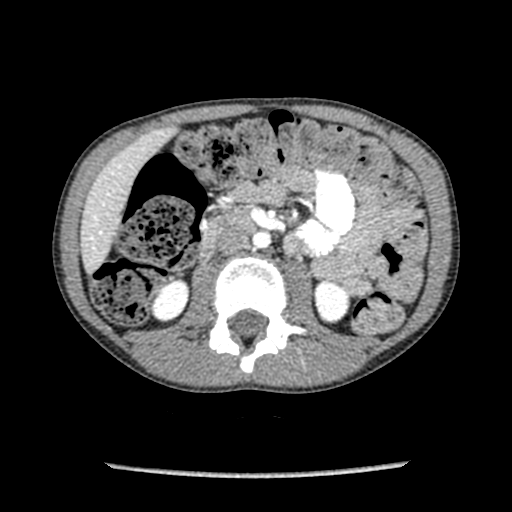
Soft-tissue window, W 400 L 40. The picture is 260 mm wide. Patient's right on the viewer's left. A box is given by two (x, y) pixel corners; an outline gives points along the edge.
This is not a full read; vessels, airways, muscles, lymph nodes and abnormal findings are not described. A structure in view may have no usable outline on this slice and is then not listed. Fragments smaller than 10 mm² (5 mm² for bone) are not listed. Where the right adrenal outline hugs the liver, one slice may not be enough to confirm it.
Axial CT image, male aged 8, with intravenous and oral contrast.
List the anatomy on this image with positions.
Liver: outline (168, 127) (177, 128) (149, 154) (135, 172) (103, 257) (93, 271) (88, 271) (83, 262) (81, 232) (83, 209) (92, 186) (109, 161) (123, 148) (151, 132)
Duodenum: outline (232, 209) (246, 209) (248, 211) (250, 219) (257, 230) (252, 232) (238, 227) (229, 227) (223, 229) (216, 238) (210, 257) (207, 260) (203, 261) (201, 259) (201, 244) (204, 231) (209, 220) (218, 212)
Small intestine: outline (290, 161) (313, 162) (342, 171) (363, 182) (387, 202) (391, 219) (377, 245) (377, 277) (361, 291) (354, 292) (337, 281) (315, 277) (304, 257) (283, 249) (282, 239) (313, 215) (313, 205) (307, 196) (294, 195) (279, 207) (247, 204) (226, 207) (210, 215) (206, 213) (206, 207) (219, 193) (250, 176)
Large intestine: outline (254, 115) (309, 116) (360, 128) (391, 145) (417, 175) (429, 204) (429, 255) (419, 297) (408, 316) (391, 334) (384, 337) (361, 336) (352, 325) (352, 317) (357, 301) (381, 276) (378, 250) (388, 232) (397, 224) (394, 205) (381, 190) (357, 173) (335, 163) (301, 156) (254, 169) (226, 183) (206, 201) (201, 209) (192, 256) (154, 287) (143, 320) (132, 324) (114, 323) (103, 317) (90, 302) (91, 277) (106, 260) (129, 192) (145, 162) (180, 132)
Right kidney: outline (176, 281) (182, 282) (187, 287) (185, 300) (180, 310) (174, 316) (168, 319) (161, 319) (155, 316) (153, 313) (154, 301) (163, 287)
Left kidney: outline (323, 282) (329, 282) (334, 284) (343, 290) (347, 296) (346, 311) (342, 316) (333, 321) (326, 319) (321, 314) (316, 305) (315, 290) (316, 287)
Bones: outline (238, 258) (261, 259) (273, 265) (281, 276) (285, 296) (285, 306) (279, 315) (286, 324) (304, 330) (290, 333) (285, 346) (277, 353) (257, 356) (250, 372) (244, 371) (240, 364) (254, 352) (256, 344) (267, 337) (269, 318) (266, 315) (247, 307) (226, 318) (229, 337) (238, 346) (236, 354) (218, 353) (209, 345) (210, 333) (219, 315) (215, 305) (217, 280) (223, 269)
Skin surface: outline (242, 97) (322, 98) (363, 108) (417, 135) (438, 155) (449, 175) (458, 215) (459, 263) (447, 304) (429, 330) (406, 351) (379, 369) (339, 387) (309, 393) (254, 390) (205, 393) (162, 385) (127, 367) (101, 347) (75, 319) (60, 292) (52, 257) (54, 222) (66, 180) (87, 146) (110, 128) (145, 114) (191, 102)